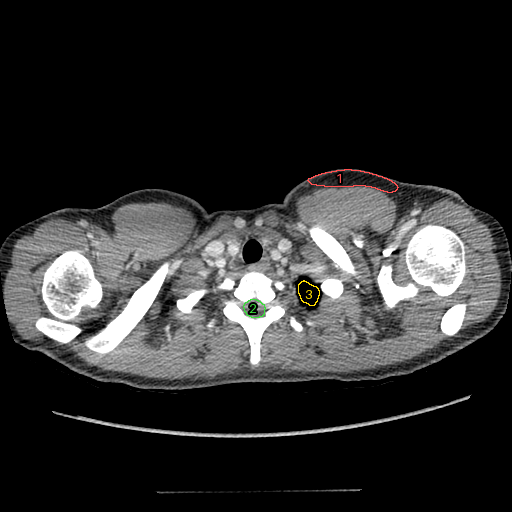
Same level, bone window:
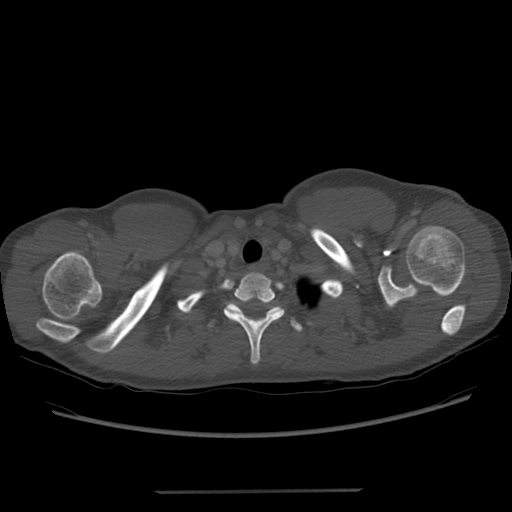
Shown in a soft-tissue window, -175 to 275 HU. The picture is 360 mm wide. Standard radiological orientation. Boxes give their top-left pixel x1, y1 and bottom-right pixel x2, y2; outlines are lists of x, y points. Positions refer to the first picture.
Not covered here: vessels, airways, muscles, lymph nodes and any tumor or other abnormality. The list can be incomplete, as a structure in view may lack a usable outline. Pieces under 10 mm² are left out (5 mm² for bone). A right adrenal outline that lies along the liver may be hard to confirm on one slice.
Axial CT image, 16-year-old girl, with intravenous and oral contrast.
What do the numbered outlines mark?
1: left breast
2: spinal canal
3: left lung
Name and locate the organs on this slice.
- Spinal canal: x1=243 y1=299 x2=265 y2=317
- Esophagus: x1=251 y1=261 x2=268 y2=269
- Left lung: x1=298 y1=280 x2=319 y2=305
- Left breast: outline [344, 169, 360, 170, 382, 176, 394, 182, 398, 187, 395, 191, 387, 192, 364, 185, 316, 185, 311, 184, 307, 180, 308, 178, 321, 173]
- Bones: x1=36 y1=318 x2=80 y2=342; outline [68, 251, 77, 251, 86, 258, 92, 268, 94, 277, 101, 285, 102, 295, 94, 307, 87, 304, 83, 305, 77, 315, 69, 319, 61, 319, 49, 310, 43, 299, 42, 286, 47, 269, 58, 257]; outline [162, 268, 165, 270, 162, 284, 152, 304, 140, 320, 112, 350, 102, 354, 90, 349, 86, 345, 86, 342, 104, 330, 123, 311, 135, 291, 154, 277]; outline [195, 290, 203, 290, 203, 293, 191, 307, 191, 311, 188, 313, 183, 313, 177, 307, 177, 301, 186, 298, 192, 291]; x1=221 y1=279 x2=232 y2=289; outline [249, 272, 260, 273, 270, 281, 270, 287, 275, 296, 273, 298, 274, 301, 269, 301, 268, 303, 271, 306, 278, 305, 284, 310, 283, 315, 270, 323, 263, 331, 260, 340, 260, 359, 256, 364, 250, 361, 250, 345, 245, 330, 239, 323, 230, 320, 223, 312, 226, 306, 225, 302, 233, 301, 239, 302, 236, 304, 247, 317, 257, 319, 265, 316, 265, 313, 269, 309, 266, 303, 263, 303, 256, 297, 242, 302, 234, 295, 242, 276]; x1=276 y1=285 x2=283 y2=289; x1=290 y1=318 x2=302 y2=331; outline [317, 226, 320, 226, 324, 231, 332, 236, 345, 250, 347, 258, 344, 263, 342, 264, 337, 262, 325, 253, 313, 240, 310, 231]; x1=321 y1=278 x2=343 y2=298; outline [383, 266, 389, 266, 391, 268, 391, 278, 396, 285, 405, 287, 410, 283, 413, 284, 417, 289, 415, 294, 411, 297, 399, 300, 393, 306, 390, 307, 385, 302, 377, 281, 377, 277]; outline [430, 225, 441, 226, 451, 231, 463, 244, 465, 272, 461, 283, 447, 296, 438, 295, 429, 285, 425, 286, 415, 281, 406, 263, 405, 252, 411, 239, 422, 228]; x1=440 y1=304 x2=465 y2=335
- Skin surface: outline [337, 169, 364, 170, 401, 182, 445, 188, 498, 222, 510, 242, 510, 295, 503, 314, 492, 329, 460, 351, 427, 367, 385, 379, 246, 381, 164, 390, 138, 389, 91, 379, 24, 347, 15, 338, 1, 296, 0, 246, 1, 241, 24, 224, 57, 210, 103, 206, 144, 189, 176, 192, 212, 211, 248, 210, 277, 202, 308, 178]